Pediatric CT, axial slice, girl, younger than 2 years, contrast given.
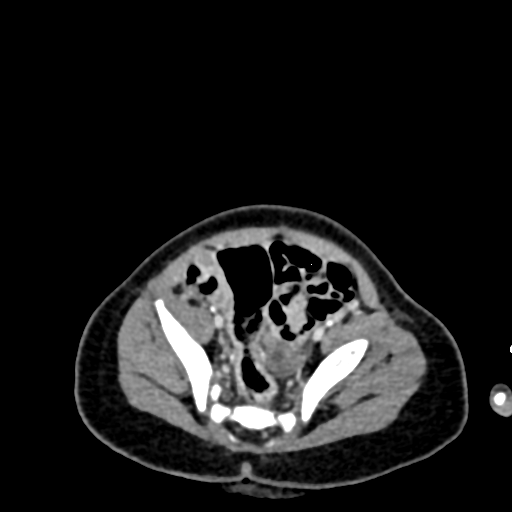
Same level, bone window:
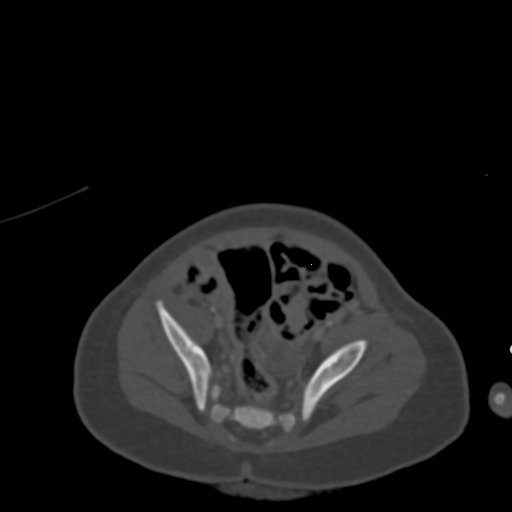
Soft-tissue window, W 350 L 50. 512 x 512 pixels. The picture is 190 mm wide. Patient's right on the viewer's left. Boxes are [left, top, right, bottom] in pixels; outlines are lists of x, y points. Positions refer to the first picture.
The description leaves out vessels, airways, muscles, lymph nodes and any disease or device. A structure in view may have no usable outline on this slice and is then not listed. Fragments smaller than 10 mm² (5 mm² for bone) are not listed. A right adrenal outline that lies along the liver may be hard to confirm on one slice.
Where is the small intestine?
Outline 276,232 284,233 309,250 348,265 359,290 355,304 333,313 312,330 296,369 284,378 276,377 265,366 259,353 265,312 274,294 275,283 267,240.
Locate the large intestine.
Outline 246,244 265,245 273,272 273,291 265,307 257,352 263,365 275,377 278,389 271,398 255,403 246,401 237,392 235,350 227,331 228,309 192,299 181,286 182,274 197,252 208,249 213,257 216,250.
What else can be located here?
- Skeleton: outline 158,300 163,302 164,307 172,317 201,347 209,362 211,374 208,381 205,408 202,411 196,404 188,373 163,330 155,303; [211, 385, 220, 399]; [211, 404, 229, 422]; [231, 406, 275, 428]; [278, 413, 295, 431]; outline 359,339 364,339 367,344 357,364 348,374 328,389 317,402 309,417 306,420 302,419 303,391 314,372 335,350; [496, 394, 503, 405]
- Outer skin contour: outline 246,204 299,206 340,222 361,238 398,282 445,326 461,354 469,388 467,418 450,443 416,463 368,481 337,487 296,489 256,479 199,481 162,473 117,453 86,426 76,405 74,366 80,339 98,305 169,238 213,213; [487, 381, 511, 419]